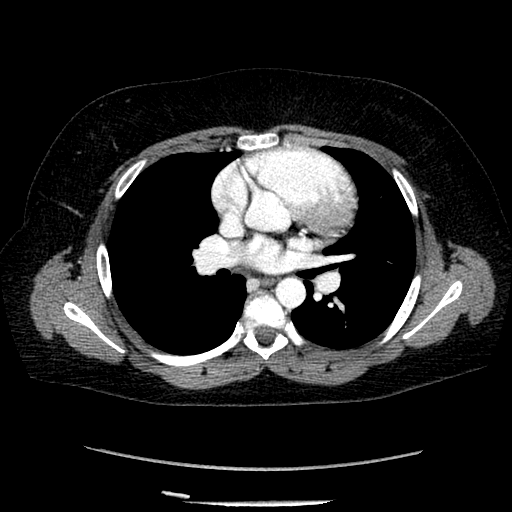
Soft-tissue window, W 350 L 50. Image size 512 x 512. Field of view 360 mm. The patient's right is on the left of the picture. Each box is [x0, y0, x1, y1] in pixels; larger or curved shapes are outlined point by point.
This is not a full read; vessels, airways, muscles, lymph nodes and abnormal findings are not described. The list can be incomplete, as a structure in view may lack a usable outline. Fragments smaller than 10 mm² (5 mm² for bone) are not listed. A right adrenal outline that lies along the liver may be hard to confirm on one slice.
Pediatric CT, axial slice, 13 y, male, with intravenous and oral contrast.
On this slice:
- Spinal canal: outline 262,325 267,325 273,329 274,336 272,340 268,342 262,342 257,338 256,331
- Right lung: outline 216,152 232,152 236,156 214,175 209,186 209,201 217,217 217,226 191,248 189,266 200,277 216,276 219,270 226,270 231,276 242,276 245,298 225,340 197,353 173,353 147,341 120,308 112,282 108,244 120,201 143,172 169,156; about 93.4 cm² on this slice
- Left lung: outline 329,148 360,152 388,174 409,212 415,243 413,272 395,314 374,337 351,347 317,343 305,337 292,320 293,311 309,294 308,285 314,302 326,299 325,304 329,308 336,307 344,315 346,313 346,305 335,293 342,282 342,264 358,254 354,251 327,253 326,249 347,236 355,226 360,194 349,169 327,151; about 60.6 cm² on this slice
- Heart: outline 281,146 310,148 339,162 353,181 357,205 351,225 331,244 299,259 269,261 254,256 235,239 212,201 211,187 217,175 234,160 251,152; about 64.4 cm² on this slice
- Esophagus: [259, 277, 275, 286]
- Skeleton: outline 67,302 70,302 77,306 110,341 123,351 118,351 86,325 69,318 64,311 64,305; outline 100,246 102,246 107,253 107,260 109,265 111,285 108,295 106,295 104,292 97,269 96,257; outline 139,161 142,161 144,163 143,165 126,189 121,195 117,197 116,188 119,181 125,173; outline 238,323 243,328 243,331 239,335 238,340 231,347 218,355 215,355 203,361 186,366 176,366 165,363 153,355 157,354 164,356 185,357 195,356 209,352 226,342 234,333 236,325; outline 248,134 258,136 264,134 274,134 277,137 277,142 268,147 257,147 254,149 245,149 240,147 240,139 244,135; outline 249,329 252,331 257,342 257,345 260,348 270,348 279,334 286,338 287,342 285,345 272,352 265,359 256,351 251,349 244,342 244,339; outline 265,296 272,298 281,308 284,320 281,325 272,326 266,323 259,323 253,325 256,322 256,320 246,315 246,309 250,302 256,298 262,298; [285, 322, 300, 344]; outline 417,276 419,277 419,288 415,301 408,316 398,330 388,339 384,340 396,314 408,293 412,282; outline 395,171 402,176 411,188 417,207 416,213 413,213 408,206 394,176; outline 457,281 461,284 461,291 459,295 454,300 440,308 420,328 410,336 405,338 403,336 404,334 411,331 422,322 435,309 450,286
- Outer skin contour: outline 242,68 287,68 383,80 422,96 457,129 487,173 510,225 510,294 493,349 481,367 380,399 252,407 145,403 82,387 49,383 30,373 16,344 1,294 0,249 20,225 32,180 57,135 84,106 119,88 189,80